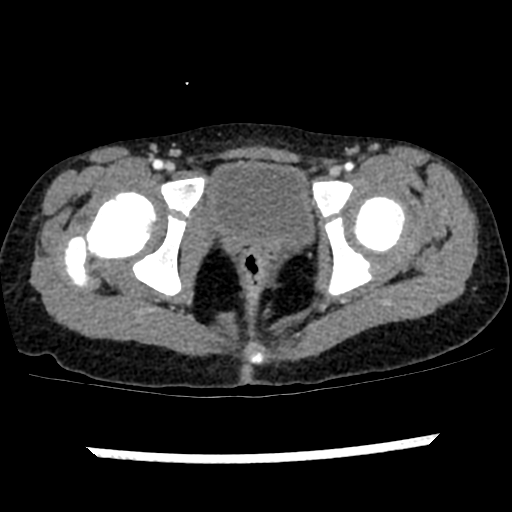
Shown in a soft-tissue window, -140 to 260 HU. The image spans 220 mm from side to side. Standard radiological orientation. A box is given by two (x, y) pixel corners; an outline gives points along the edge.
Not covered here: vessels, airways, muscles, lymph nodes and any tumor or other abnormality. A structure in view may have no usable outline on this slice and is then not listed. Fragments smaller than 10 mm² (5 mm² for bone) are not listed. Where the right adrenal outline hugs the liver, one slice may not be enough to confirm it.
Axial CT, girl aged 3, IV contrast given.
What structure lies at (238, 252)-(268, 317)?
Rectum.
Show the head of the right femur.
Outline (126, 192) (143, 196) (153, 206) (154, 220) (145, 227) (149, 237) (138, 251) (128, 256) (103, 257) (89, 250) (83, 263) (87, 283) (84, 286) (75, 284) (65, 265) (65, 251) (69, 241) (76, 236) (85, 240) (100, 207) (118, 194); area 7.9 cm².
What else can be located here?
- Bladder: outline (231, 162) (271, 163) (304, 171) (314, 230) (311, 241) (235, 241) (218, 235) (208, 217) (209, 182) (216, 168); area 14.3 cm²
- Uterus with cervix: (239, 242)-(270, 251)
- Head of the left femur: (355, 197)-(403, 250); area 3.8 cm²
- Remaining bones: outline (169, 215) (185, 222) (176, 257) (180, 289) (173, 295) (162, 293) (139, 280) (132, 268) (136, 262) (155, 252) (163, 243) (167, 233); (161, 177)-(204, 215); (313, 181)-(352, 216); outline (338, 217) (342, 220) (343, 234) (347, 244) (369, 263) (368, 272) (371, 278) (365, 283) (350, 290) (334, 295) (329, 291) (334, 265) (333, 252) (325, 225)
- Body surface (skin): outline (236, 122) (396, 139) (423, 147) (454, 163) (475, 182) (493, 213) (510, 256) (509, 298) (480, 333) (449, 353) (392, 371) (308, 385) (222, 390) (137, 387) (88, 378) (25, 351) (18, 344) (1, 303) (4, 299) (0, 245) (1, 234) (35, 182) (62, 160) (103, 144)